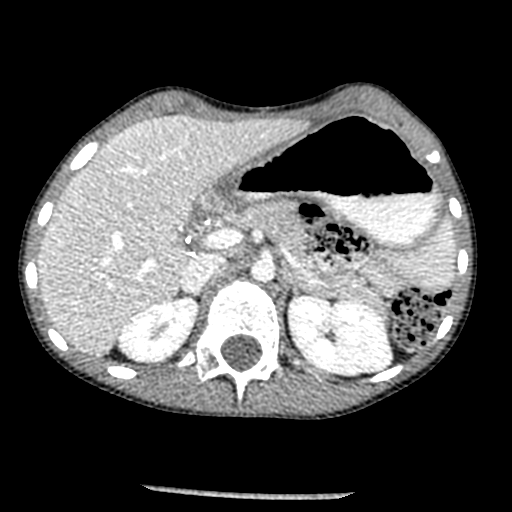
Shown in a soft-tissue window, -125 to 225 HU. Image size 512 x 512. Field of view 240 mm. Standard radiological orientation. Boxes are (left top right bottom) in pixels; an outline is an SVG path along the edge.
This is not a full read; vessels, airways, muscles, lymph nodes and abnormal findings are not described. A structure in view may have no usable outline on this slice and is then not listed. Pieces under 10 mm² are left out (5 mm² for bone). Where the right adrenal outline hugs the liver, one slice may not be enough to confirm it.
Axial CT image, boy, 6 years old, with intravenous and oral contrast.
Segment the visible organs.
The liver is at outline M169 115L213 121L291 118L310 123L294 137L234 167L193 198L191 213L194 221L185 228L181 239L190 253L176 293L147 303L131 313L119 327L109 350L101 355H88L73 347L59 333L44 307L38 283V258L44 232L63 190L99 148L133 124Z. The right kidney is at outline M185 297H191L197 302L199 306L197 316L188 336L169 358L157 363H142L120 350L118 346L120 331L135 313L157 302Z. Duodenum at outline M219 183L223 186L227 194L240 204L238 206L230 208L218 214L205 211L194 206L195 199L203 191Z. Spinal canal: outline M237 334H246L255 337L259 342L261 349L260 358L252 366L244 371H238L232 367L223 357L221 352L222 342L226 338Z. The pancreas is at outline M277 200H288L295 206L303 242V260L307 267L319 276L353 277L360 280L384 303L386 322L382 313L365 301L349 297L315 295L290 284L287 269L294 273L296 271L293 255L259 228L232 224L224 216L247 206Z. Stomach: outline M353 112L373 114L394 127L424 162L439 189L443 202L441 215L430 235L415 247L397 249L382 245L315 199L286 196L244 202L231 195L225 186L235 172L283 148L316 126Z. Left adrenal gland at (285 285 299 294). Left kidney: outline M298 296L319 298L329 303L348 300L376 312L388 337L391 351L389 364L366 375H339L313 365L301 354L290 333L289 303Z. Large intestine: outline M303 199L324 206L372 242L371 253L357 270L348 274H326L311 268L306 259V243L298 212V204Z; outline M410 286H418L432 293L446 288H451L453 291L449 307L433 337L422 349L414 353L397 348L390 335L392 317L389 302L398 291Z. The small intestine is at outline M446 209L449 213L455 249V272L450 286L430 288L410 284L386 296L359 273L378 250L412 251L424 245L432 237Z. The bones are at (25 262 37 288); (38 202 52 225); (48 329 67 350); (70 142 97 169); (108 366 136 379); (178 352 194 366); outline M235 281L257 286L266 293L275 307L279 327L276 355L278 366L265 380L250 378L243 387L240 398L231 374L219 373L202 380L196 367L199 364L197 343L208 325L210 306L218 292Z with a hole M240 333L253 336L262 346L259 361L242 372L231 368L219 350L228 337Z; (371 365 402 381); (426 151 439 162); (436 316 452 338); (449 198 461 217); (457 250 468 273). Skin surface at outline M354 82L375 84L391 92L435 133L453 163L471 207L477 242L473 297L459 335L433 368L399 391L338 417L315 420L204 417L161 411L108 393L66 370L45 350L30 325L22 302L18 281L20 242L27 216L43 185L64 155L87 131L132 98L164 86L189 88L237 104L265 106L301 100Z.